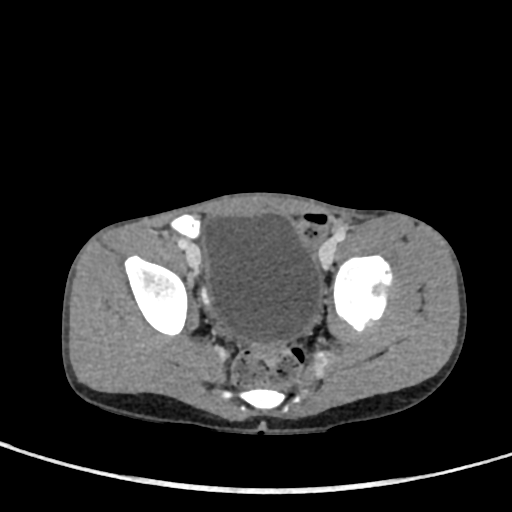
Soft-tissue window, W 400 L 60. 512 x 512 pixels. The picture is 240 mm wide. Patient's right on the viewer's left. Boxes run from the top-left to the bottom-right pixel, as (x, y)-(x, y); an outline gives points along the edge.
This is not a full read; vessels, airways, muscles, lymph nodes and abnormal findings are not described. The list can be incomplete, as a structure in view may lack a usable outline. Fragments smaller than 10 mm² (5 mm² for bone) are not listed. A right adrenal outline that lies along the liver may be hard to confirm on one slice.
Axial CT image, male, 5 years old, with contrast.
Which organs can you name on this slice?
Small bowel, large bowel, bladder and rectum.
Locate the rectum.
Outline (291, 342) (300, 344) (307, 354) (307, 363) (303, 374) (293, 387) (286, 391) (277, 391) (266, 387) (241, 389) (235, 386) (231, 379) (230, 370) (234, 358) (242, 349) (248, 345) (277, 346); area 6.8 cm².
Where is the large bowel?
Outline (301, 212) (325, 212) (329, 216) (329, 232) (315, 250) (312, 247) (298, 222) (297, 216); area 1.9 cm².
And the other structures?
- Small bowel: outline (186, 213) (199, 214) (201, 216) (199, 234) (197, 237) (193, 239) (180, 233) (170, 225) (170, 222) (174, 218); (201, 282)-(215, 319); area 2.0 cm²
- Bladder: outline (266, 209) (291, 216) (305, 236) (319, 268) (321, 307) (312, 326) (297, 338) (282, 343) (255, 344) (230, 336) (218, 322) (208, 290) (201, 232) (209, 211) (250, 213); area 29.7 cm²
- Bone: outline (135, 255) (169, 270) (183, 284) (187, 299) (186, 317) (178, 333) (170, 335) (157, 330) (149, 323) (139, 308) (125, 268) (126, 260); outline (256, 389) (276, 391) (283, 395) (283, 399) (277, 405) (270, 408) (256, 407) (241, 396) (241, 394) (244, 392); outline (376, 255) (387, 263) (391, 274) (388, 285) (380, 282) (372, 288) (372, 293) (376, 295) (379, 295) (383, 290) (385, 307) (379, 318) (370, 319) (363, 329) (358, 331) (336, 311) (334, 284) (340, 267) (345, 262) (355, 257)
- Body surface (skin): outline (245, 192) (285, 193) (325, 204) (399, 212) (426, 223) (447, 241) (463, 278) (466, 327) (453, 368) (431, 394) (391, 415) (322, 432) (290, 435) (226, 433) (143, 421) (100, 409) (77, 394) (66, 376) (62, 359) (62, 306) (70, 268) (86, 242) (100, 230) (123, 220)